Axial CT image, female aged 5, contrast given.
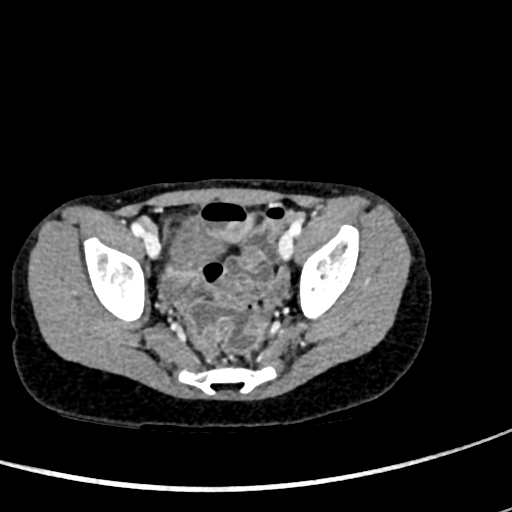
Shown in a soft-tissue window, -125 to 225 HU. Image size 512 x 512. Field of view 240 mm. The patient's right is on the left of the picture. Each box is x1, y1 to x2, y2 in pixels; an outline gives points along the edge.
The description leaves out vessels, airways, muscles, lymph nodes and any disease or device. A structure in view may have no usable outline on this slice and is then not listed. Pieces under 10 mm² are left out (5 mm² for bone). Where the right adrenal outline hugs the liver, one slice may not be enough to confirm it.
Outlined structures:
Small intestine: outline [162, 277, 173, 281, 185, 279, 189, 280, 189, 282, 179, 296, 175, 300, 171, 301, 167, 299, 159, 289, 159, 281]; outline [208, 202, 230, 202, 247, 208, 253, 216, 253, 225, 250, 231, 236, 244, 208, 234, 198, 218, 201, 206]
Large intestine: x1=168 y1=214 x2=185 y2=231; outline [272, 207, 285, 211, 287, 227, 278, 239, 278, 250, 281, 259, 289, 265, 289, 290, 276, 306, 263, 343, 258, 348, 206, 357, 192, 345, 185, 326, 186, 290, 208, 263, 223, 263, 230, 256, 240, 256, 242, 242, 263, 222, 266, 210]
Urinary bladder: outline [192, 220, 200, 225, 206, 235, 225, 243, 227, 246, 220, 256, 206, 262, 201, 267, 190, 270, 177, 269, 172, 265, 170, 260, 172, 247, 183, 225]
Uterus and cervix: x1=166 y1=264 x2=197 y2=278
Bones: outline [91, 238, 129, 256, 140, 268, 143, 275, 143, 308, 137, 318, 125, 320, 118, 317, 102, 303, 96, 294, 88, 272, 84, 249, 85, 242]; outline [266, 367, 273, 369, 275, 373, 274, 376, 259, 383, 247, 392, 242, 390, 243, 384, 240, 381, 214, 382, 210, 386, 212, 391, 207, 393, 201, 388, 186, 383, 179, 378, 180, 374, 184, 371, 193, 374, 201, 374, 222, 368, 241, 368, 255, 372]; outline [343, 226, 351, 226, 357, 231, 357, 258, 353, 272, 347, 285, 333, 303, 316, 317, 309, 317, 304, 313, 300, 302, 300, 279, 304, 265]
Skin surface: outline [212, 178, 346, 183, 370, 190, 391, 203, 417, 235, 431, 282, 429, 322, 413, 363, 379, 397, 346, 411, 285, 428, 190, 430, 167, 426, 117, 427, 71, 419, 42, 407, 22, 384, 12, 350, 11, 272, 28, 234, 52, 210, 80, 196, 153, 183]